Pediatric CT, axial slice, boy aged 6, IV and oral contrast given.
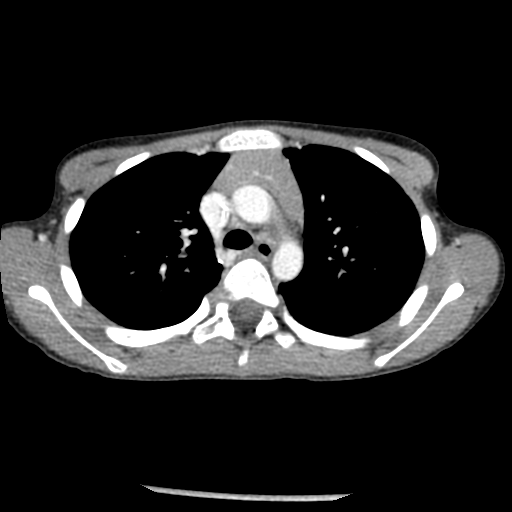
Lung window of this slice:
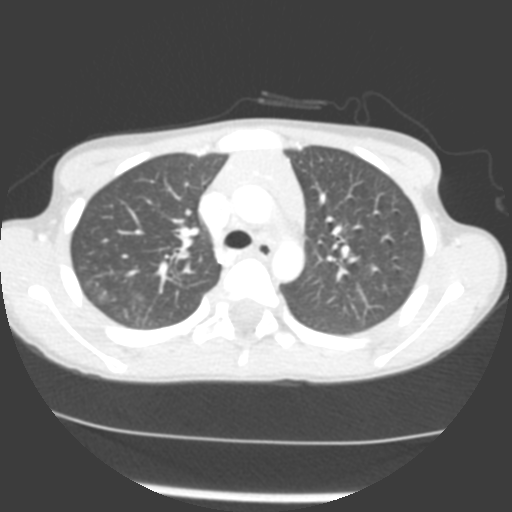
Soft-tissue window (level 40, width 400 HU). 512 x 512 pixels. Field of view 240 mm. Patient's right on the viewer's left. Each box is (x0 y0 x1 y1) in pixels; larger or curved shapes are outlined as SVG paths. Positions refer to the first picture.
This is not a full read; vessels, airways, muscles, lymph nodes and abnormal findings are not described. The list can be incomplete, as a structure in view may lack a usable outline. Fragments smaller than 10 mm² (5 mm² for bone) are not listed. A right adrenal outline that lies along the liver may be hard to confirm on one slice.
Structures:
Spinal canal: (230 299 260 332)
Right lung: outline M173 152L196 156L211 152L227 155L223 166L201 196L197 209L211 237L221 273L197 308L183 320L154 329L126 327L102 313L84 295L72 267L70 238L88 200L96 191L134 166L154 156Z with a hole M183 226L198 229L184 257L180 254L179 237V229Z; 43.9 cm²
Left lung: outline M310 144L346 150L384 172L410 199L419 218L424 257L409 296L382 322L350 335L325 333L302 324L291 314L279 290L281 284L299 274L304 264V201L284 151Z; 43.6 cm²
Thymus: outline M238 150H275L283 155L302 201V223L298 229L285 216L269 191L261 185L243 183L228 192H218L211 188L229 155Z; 7.7 cm²
Esophagus: (252 240 275 264)
Bones: outline M33 285H39L48 292L59 314L75 332L98 351L114 358L125 365V369L123 371H112L97 354L76 339L60 322L47 304L38 299L33 298L28 293L29 288Z; outline M62 266L69 268L77 281L81 294L80 305H77L72 300L64 287L61 278Z; (64 198 84 232); outline M204 298L207 299L209 305L207 314L186 333L175 334L163 341L146 346H128L115 342L106 332L109 327L138 331H150L174 326L189 318L199 308Z; (116 152 148 173); outline M219 303L227 304V314L234 329L232 338L229 339L222 335H217L206 339L201 343H197L193 337L196 327L215 315L216 306Z; (220 130 279 150); (224 259 277 306); (239 352 247 364); (256 311 277 336); (276 334 294 347); outline M285 312L298 324L314 332L340 338L356 340L362 339L365 341L360 347L350 349H334L308 343L304 341L286 322L284 317Z; outline M356 147L363 148L379 158L385 164L388 171L383 170L372 162L362 157L355 150Z; outline M455 282H458L463 287L462 293L455 299L446 303L426 327L413 340L396 352L385 363L380 366L376 365L375 361L380 356L393 351L422 325L436 308L448 287Z; outline M424 285L427 287V292L417 312L408 323L400 325L399 322L402 309L411 295L418 288Z; (421 215 436 254)
Skin surface: outline M250 119L384 130L406 136L424 146L437 166V190L445 211L456 221L489 236L502 254L504 280L483 317L457 342L422 363L383 375L341 381L115 379L64 365L31 344L15 329L1 303V225L31 218L46 207L58 166L66 155L84 144L104 138Z